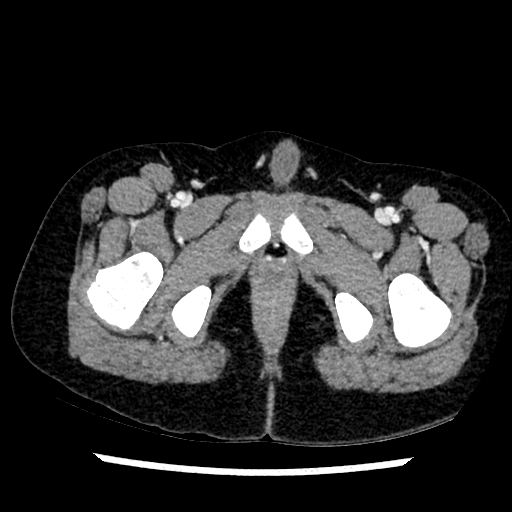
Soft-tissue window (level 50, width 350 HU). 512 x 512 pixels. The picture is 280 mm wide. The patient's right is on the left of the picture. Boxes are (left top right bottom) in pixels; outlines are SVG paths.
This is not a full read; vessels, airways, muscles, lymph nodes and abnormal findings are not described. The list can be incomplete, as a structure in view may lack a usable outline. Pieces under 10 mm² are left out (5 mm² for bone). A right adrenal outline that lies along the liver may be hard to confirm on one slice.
CT, axial slice, 9 y, boy, contrast-enhanced.
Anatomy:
| Organ or tissue | Where |
|---|---|
| Right proximal femur | outline M141 252L155 257L161 264L163 274L135 323L130 328H121L98 316L90 304L87 290L98 270L114 266Z |
| Left proximal femur | outline M404 273L416 276L449 308V320L444 330L431 341L414 347L404 345L397 339L393 329L388 298L390 283L398 275Z |
| Other bones | outline M202 285L209 288L211 292L210 300L200 328L193 336H187L176 326L172 317V311L174 306L186 294Z; outline M258 214L263 217L269 224L270 236L265 243L250 252H247L240 248L239 240Z; outline M292 214L296 217L312 241V249L307 253L302 254L296 251L282 239V235L280 232L285 223L284 221Z; outline M342 292L348 293L353 296L369 312L372 318V324L368 332L361 339L356 341H350L346 337L339 321L335 298L339 293Z |
| Skin surface | outline M268 131L294 134L369 161L409 164L456 174L487 191L510 217V298L481 375L461 407L445 422L394 439L339 447L289 445L269 440L224 442L171 433L122 417L71 392L41 372L22 353L11 322L16 282L50 204L80 167L101 154L132 145L158 142L216 145Z |